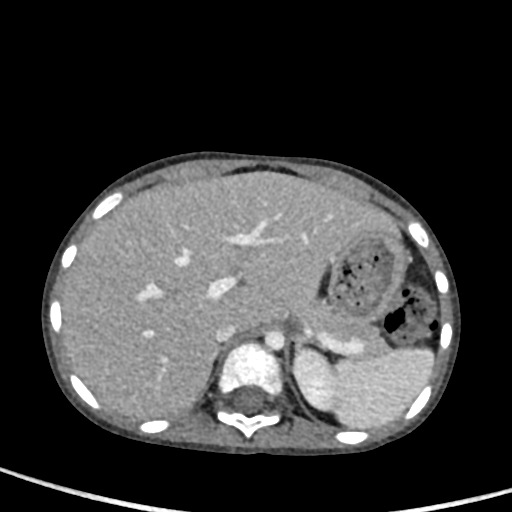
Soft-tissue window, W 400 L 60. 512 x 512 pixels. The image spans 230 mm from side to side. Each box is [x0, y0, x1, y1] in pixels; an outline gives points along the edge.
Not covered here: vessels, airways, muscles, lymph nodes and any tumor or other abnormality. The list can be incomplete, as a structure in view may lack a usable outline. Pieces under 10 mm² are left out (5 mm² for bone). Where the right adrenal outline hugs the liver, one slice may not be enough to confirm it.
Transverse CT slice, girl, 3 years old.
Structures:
- Liver: outline 260,171 280,172 337,190 389,219 400,229 402,236 373,228 353,235 324,266 314,297 290,316 264,321 242,331 236,331 230,321 224,322 215,332 215,343 197,396 182,413 168,418 140,419 112,410 84,383 66,346 63,293 68,273 83,242 110,211 143,190
- Right adrenal: outline 218,345 220,345 220,348 217,357 208,379 201,391 211,358
- Vertebral canal: [233, 385, 264, 413]
- Left adrenal: [291, 333, 327, 354]
- Left kidney: [292, 347, 340, 411]
- Pancreas: outline 320,296 342,318 360,325 375,326 379,330 381,337 391,347 391,350 364,359 350,359 349,356 360,352 364,348 364,342 360,338 352,336 346,341 341,341 322,331 307,327 298,322 295,319 296,316
- Stomach: outline 366,231 382,232 398,239 405,247 406,261 399,287 382,312 371,321 357,322 335,310 329,298 328,287 332,266 338,254 355,237
- Spleen: outline 409,346 427,347 434,351 429,376 409,406 393,419 375,427 353,429 343,425 334,414 342,391 334,362 338,359 364,361
- Large bowel: outline 411,280 425,286 433,294 439,310 440,325 437,333 429,339 395,345 382,332 381,320 403,287
- Bone: [50, 303, 61, 329]; [62, 247, 75, 266]; [72, 377, 96, 406]; [94, 194, 120, 217]; [142, 420, 166, 431]; outline 222,412 228,414 241,414 249,418 254,416 274,416 276,418 276,421 274,423 259,427 249,435 247,435 239,428 222,421 219,418 219,414; [221, 345, 279, 392]; [338, 432, 365, 443]; [408, 388, 429, 417]; [409, 224, 427, 245]; [436, 273, 447, 291]; [440, 325, 451, 346]
- Body surface (skin): outline 198,151 309,157 345,164 386,184 422,216 437,238 454,277 459,301 459,342 441,397 414,429 382,446 344,456 297,459 261,454 197,454 149,447 124,439 89,420 68,400 51,369 42,333 43,290 60,243 92,200 121,176 161,158